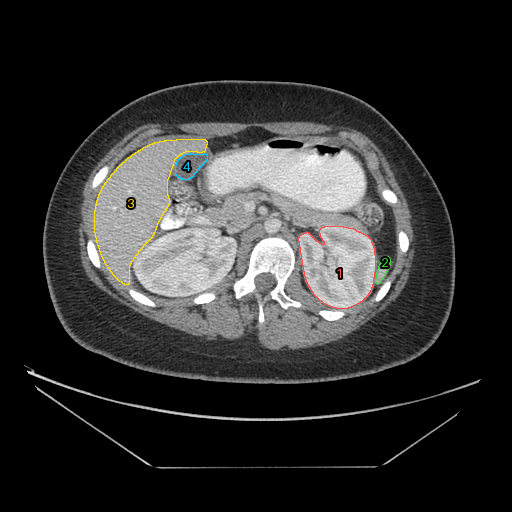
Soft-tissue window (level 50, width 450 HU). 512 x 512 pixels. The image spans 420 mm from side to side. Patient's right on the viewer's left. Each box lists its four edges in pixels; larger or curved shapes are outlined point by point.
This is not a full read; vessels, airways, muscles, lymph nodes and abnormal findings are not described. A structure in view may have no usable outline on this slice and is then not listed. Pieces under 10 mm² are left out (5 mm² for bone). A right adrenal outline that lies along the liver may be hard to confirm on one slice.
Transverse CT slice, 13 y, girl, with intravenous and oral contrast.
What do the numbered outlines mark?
1: left kidney
2: spleen
3: liver
4: gallbladder
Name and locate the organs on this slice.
Vertebral canal at outline (261, 273) (268, 273) (274, 277) (275, 283) (270, 288) (265, 290) (257, 288) (255, 284) (255, 277). The liver is at outline (176, 139) (205, 139) (207, 144) (204, 152) (186, 151) (174, 160) (167, 180) (169, 204) (154, 234) (131, 262) (129, 283) (124, 284) (107, 267) (96, 242) (94, 210) (98, 194) (110, 175) (132, 154) (154, 142). Gallbladder: outline (190, 153) (204, 153) (207, 155) (207, 159) (192, 177) (189, 179) (182, 179) (175, 174) (175, 165) (177, 160) (181, 156). Spleen: outline (385, 256) (389, 257) (390, 264) (385, 275) (377, 284) (375, 282) (376, 273) (381, 259). Stomach: outline (275, 137) (312, 139) (351, 152) (359, 159) (365, 176) (366, 187) (360, 202) (347, 211) (325, 212) (308, 209) (257, 187) (226, 196) (213, 195) (205, 189) (203, 172) (213, 156). Pancreas at outline (247, 192) (267, 193) (306, 210) (320, 214) (348, 215) (361, 223) (367, 231) (364, 232) (354, 227) (341, 224) (306, 225) (292, 219) (269, 202) (257, 203) (252, 200) (248, 200) (243, 204) (243, 211) (239, 215) (228, 218) (223, 210) (225, 201) (232, 196). The duodenum is at outline (214, 207) (221, 209) (224, 218) (224, 222) (221, 225) (200, 225) (191, 224) (189, 222) (197, 214). Large bowel at outline (173, 180) (191, 184) (195, 190) (197, 199) (201, 204) (201, 208) (194, 211) (189, 216) (186, 222) (180, 227) (162, 229) (160, 227) (160, 223) (171, 205) (171, 199) (168, 189) (170, 183); outline (369, 201) (376, 203) (383, 213) (383, 223) (379, 227) (371, 227) (366, 225) (358, 219) (354, 213) (354, 211) (361, 204). The right kidney is at outline (188, 227) (217, 229) (221, 236) (234, 238) (236, 252) (231, 267) (215, 284) (192, 295) (171, 296) (147, 290) (136, 276) (132, 265) (134, 260) (154, 240). The left kidney is at outline (324, 226) (353, 228) (367, 235) (374, 247) (375, 272) (371, 290) (362, 301) (348, 308) (336, 308) (323, 303) (313, 294) (304, 276) (298, 237) (308, 232) (323, 244) (319, 229). Bone: outline (89, 241) (94, 245) (98, 254) (100, 262) (99, 266) (96, 266) (89, 258) (87, 249); outline (104, 167) (107, 168) (107, 173) (105, 177) (94, 187) (92, 185) (93, 179) (96, 174); outline (130, 290) (142, 294) (151, 300) (154, 304) (150, 306) (137, 301) (131, 296); outline (203, 293) (212, 293) (214, 295) (214, 298) (207, 303) (196, 303) (194, 300); outline (270, 237) (281, 238) (293, 252) (293, 269) (284, 284) (283, 292) (291, 300) (300, 303) (301, 305) (298, 307) (290, 305) (284, 308) (276, 299) (272, 298) (271, 292) (276, 287) (278, 281) (276, 275) (269, 270) (262, 271) (254, 277) (255, 287) (252, 291) (238, 298) (236, 297) (234, 285) (247, 273) (252, 251) (258, 243); left=258, top=306, right=264, bottom=322; outline (322, 310) (341, 311) (343, 315) (336, 320) (327, 320) (320, 314) (320, 311); left=375, top=282, right=389, bottom=300; left=383, top=190, right=396, bottom=202; outline (400, 232) (403, 232) (408, 239) (408, 246) (405, 251) (403, 251) (399, 245). The body surface (skin) is at outline (211, 80) (299, 82) (338, 90) (373, 107) (406, 140) (441, 194) (455, 248) (455, 283) (449, 315) (436, 340) (424, 352) (405, 363) (365, 377) (309, 385) (235, 385) (165, 377) (133, 369) (85, 349) (67, 333) (52, 304) (42, 251) (46, 213) (64, 167) (86, 137) (123, 106) (157, 90).